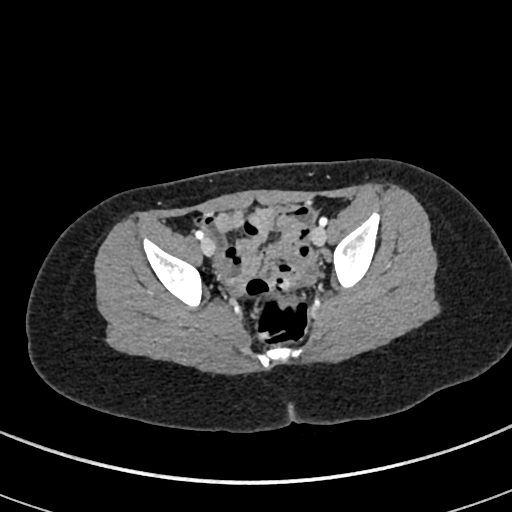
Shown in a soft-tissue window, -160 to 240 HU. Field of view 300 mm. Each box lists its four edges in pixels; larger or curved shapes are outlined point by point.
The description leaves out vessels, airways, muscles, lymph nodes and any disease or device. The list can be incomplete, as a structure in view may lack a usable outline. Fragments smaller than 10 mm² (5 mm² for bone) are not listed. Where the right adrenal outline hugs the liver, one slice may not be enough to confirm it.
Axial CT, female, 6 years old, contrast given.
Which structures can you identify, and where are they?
Small intestine: outline (272, 205) (279, 206) (275, 214) (277, 221) (294, 220) (310, 228) (309, 239) (298, 241) (285, 256) (278, 257) (268, 276) (252, 275) (242, 286) (226, 287) (212, 262) (216, 243) (193, 219) (199, 215) (208, 216) (229, 210) (241, 210) (247, 216) (256, 206) with a hole (238, 226) (243, 228) (246, 237) (238, 237) (232, 244) (226, 239) (225, 233) with a hole (271, 230) (279, 231) (281, 237) (269, 243) (266, 240)
Gonads (ovaries): left=228, top=286, right=242, bottom=298; left=298, top=263, right=319, bottom=288
Large intestine: outline (303, 241) (308, 241) (311, 244) (313, 251) (299, 273) (294, 290) (260, 301) (250, 299) (244, 293) (244, 285) (249, 279) (253, 277) (268, 278) (272, 274) (276, 261) (280, 258) (285, 258) (297, 244); left=277, top=205, right=317, bottom=226
Rectum: outline (291, 293) (296, 293) (309, 302) (310, 321) (305, 337) (296, 345) (279, 348) (261, 347) (256, 340) (254, 331) (254, 323) (260, 304)
Bones: outline (145, 239) (164, 252) (188, 263) (196, 269) (201, 282) (200, 301) (196, 306) (191, 306) (182, 301) (162, 283) (147, 258) (143, 243); left=259, top=356, right=268, bottom=366; left=267, top=348, right=289, bottom=359; left=292, top=350, right=300, bottom=356; outline (374, 213) (379, 216) (379, 221) (369, 265) (360, 279) (353, 285) (344, 287) (340, 283) (335, 270) (333, 261) (334, 251) (346, 236)
Skin surface: outline (360, 158) (398, 160) (444, 179) (481, 213) (510, 252) (511, 349) (482, 374) (444, 389) (410, 409) (386, 417) (338, 425) (292, 425) (259, 433) (228, 433) (172, 429) (95, 411) (57, 393) (35, 370) (26, 336) (26, 309) (34, 280) (59, 236) (95, 205) (126, 190) (217, 170) (279, 162)